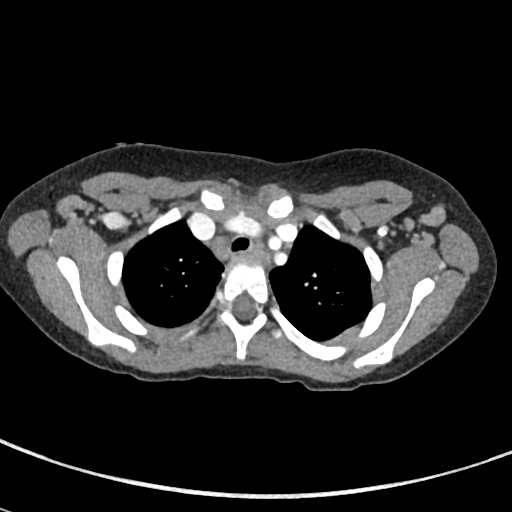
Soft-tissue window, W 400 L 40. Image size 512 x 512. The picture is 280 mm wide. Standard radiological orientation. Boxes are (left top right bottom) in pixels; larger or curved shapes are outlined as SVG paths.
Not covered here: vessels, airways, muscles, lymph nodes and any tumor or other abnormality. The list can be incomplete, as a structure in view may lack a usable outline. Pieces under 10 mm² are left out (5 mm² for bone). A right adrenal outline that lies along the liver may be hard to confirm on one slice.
CT, axial slice, 6-year-old male, contrast given.
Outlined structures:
[{"structure": "right lung", "location": ["outline M177 222L185 224L222 269L209 301L197 316L178 325H159L144 318L131 303L124 285V263L137 244Z"]},
{"structure": "spinal canal", "location": ["(233 292 255 320)"]},
{"structure": "esophagus", "location": ["(250 249 270 263)"]},
{"structure": "left lung", "location": ["outline M306 223L358 248L371 276L373 303L363 321L327 341H316L299 331L280 311L269 283L271 269L286 261L299 230Z"]},
{"structure": "bones", "location": ["outline M61 257L68 258L75 264L78 270L81 297L93 317L106 329L130 340L135 348L133 351L114 343L97 345L89 339L88 325L84 315L76 301L69 282L57 265V261Z", "(107 252 123 285)", "outline M117 306H121L129 312L146 330V332L144 334H137L127 329L120 321L116 313L115 308Z", "(149 208 180 232)", "(202 190 223 210)", "outline M225 311L230 313L236 322L243 327L250 326L261 313L264 314L266 317L265 322L248 340L245 346V355L243 358H239L237 356V345L234 333L221 318V315Z", "(224 265 266 302)", "(268 196 292 218)", "outline M273 310H277L296 330L308 339L323 346L342 347L344 349L343 353L335 358L328 360L310 355L286 335L275 317Z", "(314 216 339 237)", "outline M426 278H429L433 281L434 287L428 294L420 300L415 307L401 335L393 346L391 358L383 363H367L356 367L354 363L357 359L384 344L400 328L406 319L410 309L412 294L416 284Z", "outline M379 303L384 304V313L379 325L370 334L366 336H360V333L369 313Z", "outline M367 247L374 252L381 264L382 273L381 277L378 280L373 276L365 259L364 250Z"]},
{"structure": "skin surface", "location": ["outline M128 142L278 161L352 148L376 149L405 158L453 186L484 226L496 258L491 294L469 327L430 360L398 379L350 390L320 391L267 379L198 378L154 382L91 365L55 344L1 292V209L25 188L51 172L92 153Z"]}]